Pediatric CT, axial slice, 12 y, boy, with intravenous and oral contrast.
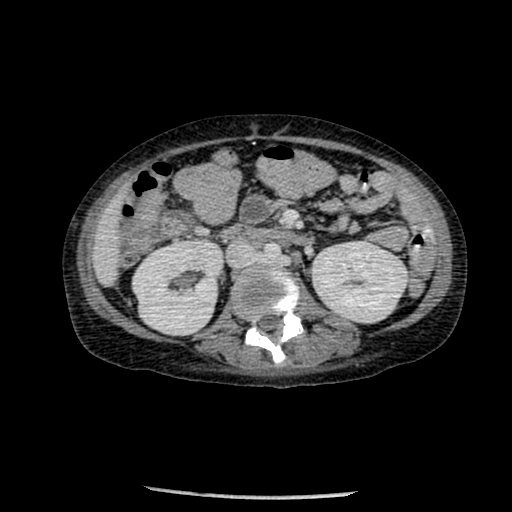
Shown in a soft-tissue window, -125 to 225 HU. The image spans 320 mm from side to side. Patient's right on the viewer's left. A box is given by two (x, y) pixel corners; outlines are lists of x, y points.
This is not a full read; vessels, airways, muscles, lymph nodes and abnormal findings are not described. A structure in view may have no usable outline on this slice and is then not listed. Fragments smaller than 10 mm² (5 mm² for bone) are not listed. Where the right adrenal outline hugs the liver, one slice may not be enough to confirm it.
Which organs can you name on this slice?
Liver, duodenum, small bowel, large bowel, right kidney and left kidney.
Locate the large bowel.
Outline (155, 160) (169, 162) (177, 170) (203, 162) (239, 168) (241, 181) (235, 210) (227, 221) (208, 225) (194, 213) (194, 203) (180, 196) (169, 179) (164, 185) (166, 195) (159, 213) (156, 244) (120, 271) (121, 226) (131, 183) (141, 169); outline (272, 143) (289, 144) (326, 160) (336, 168) (337, 176) (324, 188) (305, 198) (291, 199) (275, 194) (254, 172) (260, 152); (408, 231)-(437, 300); area 45.1 cm².
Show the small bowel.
At (160, 208)-(197, 242); (239, 193)-(287, 223); outline (362, 168) (372, 173) (379, 170) (388, 172) (400, 178) (415, 193) (427, 211) (434, 238) (416, 227) (405, 240) (402, 250) (398, 252) (365, 237) (366, 234) (382, 228) (406, 225) (400, 215) (400, 207) (394, 199) (366, 214) (333, 214) (317, 208) (319, 203) (328, 198) (343, 199) (344, 195) (338, 185) (340, 177) (345, 173) (356, 175); area 24.6 cm².
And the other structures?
Liver: outline (126, 182) (129, 184) (121, 208) (117, 270) (112, 282) (109, 285) (104, 285) (99, 281) (92, 262) (96, 230) (109, 202) (119, 188); area 8.0 cm²
Duodenum: outline (237, 222) (246, 224) (254, 228) (278, 228) (303, 232) (309, 234) (311, 236) (311, 240) (306, 244) (299, 244) (281, 239) (275, 239) (272, 241) (266, 239) (254, 239) (249, 241) (243, 236) (236, 236) (227, 241) (224, 241) (220, 234) (221, 231) (227, 226); area 4.6 cm²
Right kidney: outline (180, 240) (208, 240) (217, 244) (223, 254) (223, 264) (211, 318) (191, 333) (173, 335) (152, 329) (142, 320) (132, 291) (132, 278) (147, 255); area 27.2 cm²
Left kidney: outline (357, 240) (384, 248) (396, 256) (407, 271) (407, 283) (394, 309) (377, 322) (358, 322) (340, 315) (319, 298) (312, 285) (311, 269) (316, 256) (325, 248); area 23.9 cm²
Bone: outline (252, 328) (255, 328) (260, 335) (265, 336) (274, 345) (279, 346) (284, 356) (281, 361) (276, 362) (273, 358) (272, 353) (268, 349) (252, 345) (246, 342) (246, 334); outline (288, 280) (296, 288) (294, 291) (297, 294) (297, 298) (295, 300) (295, 305) (291, 309) (291, 312) (296, 317) (299, 318) (302, 331) (285, 341) (282, 341) (281, 338) (283, 335) (283, 327) (285, 325) (283, 319) (287, 311) (281, 310) (274, 306) (276, 306) (279, 301) (289, 294) (289, 291) (287, 289) (288, 284) (285, 283)
Body surface (skin): outline (226, 114) (295, 114) (346, 126) (394, 148) (415, 163) (442, 190) (463, 230) (467, 281) (457, 323) (436, 349) (415, 361) (362, 379) (271, 388) (190, 381) (127, 369) (98, 358) (81, 343) (68, 311) (62, 275) (64, 238) (77, 206) (99, 177) (138, 144) (176, 126)